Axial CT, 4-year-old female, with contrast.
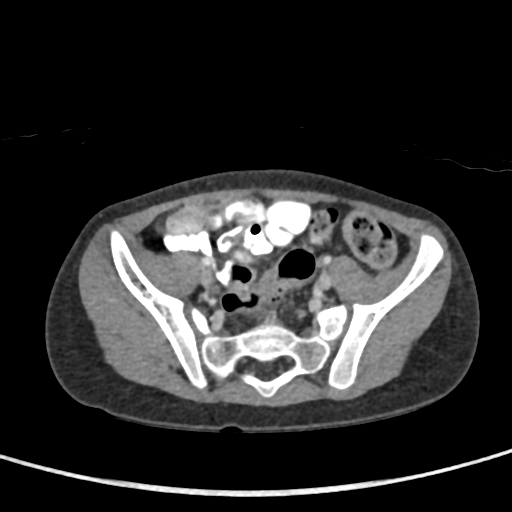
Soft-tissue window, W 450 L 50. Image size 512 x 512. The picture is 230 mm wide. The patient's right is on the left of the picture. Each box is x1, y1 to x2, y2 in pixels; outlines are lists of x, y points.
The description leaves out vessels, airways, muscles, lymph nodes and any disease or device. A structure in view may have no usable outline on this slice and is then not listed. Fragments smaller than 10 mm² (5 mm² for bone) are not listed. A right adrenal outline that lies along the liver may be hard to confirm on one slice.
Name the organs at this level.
Small intestine and large intestine.
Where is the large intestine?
Outline [298, 246, 311, 251, 317, 260, 315, 274, 307, 285, 287, 294, 276, 308, 267, 309, 258, 319, 252, 319, 242, 313, 227, 314, 223, 311, 219, 297, 231, 282, 234, 262, 253, 267, 259, 279, 266, 269, 287, 251]; x1=308 y1=206 x2=341 y2=236; outline [355, 209, 365, 210, 380, 218, 395, 232, 399, 250, 394, 262, 388, 268, 379, 271, 366, 266, 352, 254, 346, 245, 342, 234, 342, 223, 347, 213]; about 14.9 cm² on this slice.
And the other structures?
- Small intestine: outline [248, 196, 267, 203, 278, 199, 307, 202, 311, 204, 308, 222, 297, 239, 257, 262, 233, 259, 229, 264, 229, 281, 224, 287, 216, 278, 206, 255, 187, 250, 170, 252, 162, 245, 161, 223, 173, 210, 189, 204, 223, 202]; x1=308 y1=230 x2=334 y2=244; about 16.5 cm² on this slice
- Skeleton: outline [115, 232, 121, 236, 149, 282, 181, 302, 183, 315, 199, 350, 209, 336, 238, 336, 265, 326, 276, 326, 308, 340, 320, 331, 318, 314, 338, 306, 343, 307, 346, 314, 341, 332, 327, 342, 327, 356, 315, 372, 295, 375, 270, 395, 261, 393, 245, 378, 252, 376, 262, 382, 274, 380, 296, 365, 291, 356, 283, 354, 259, 359, 243, 355, 223, 376, 213, 371, 200, 354, 205, 383, 197, 386, 155, 318, 120, 277, 112, 254, 112, 235]; x1=192 y1=310 x2=208 y2=333; outline [424, 236, 432, 237, 439, 244, 442, 249, 440, 259, 425, 279, 389, 309, 376, 324, 363, 347, 353, 381, 344, 388, 333, 386, 330, 383, 332, 364, 349, 327, 354, 306, 375, 304, 393, 292, 409, 274]
- Outer skin contour: outline [268, 168, 303, 170, 346, 180, 425, 208, 450, 228, 469, 264, 479, 310, 475, 352, 457, 385, 438, 401, 402, 415, 343, 427, 269, 433, 188, 431, 142, 425, 116, 418, 72, 397, 58, 381, 50, 364, 45, 319, 56, 276, 85, 225, 112, 204, 176, 182, 217, 172]